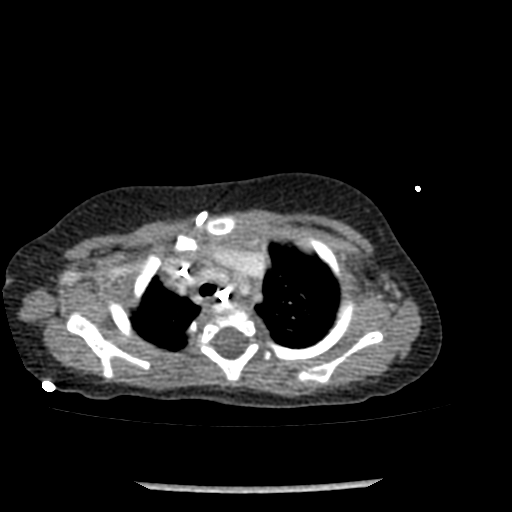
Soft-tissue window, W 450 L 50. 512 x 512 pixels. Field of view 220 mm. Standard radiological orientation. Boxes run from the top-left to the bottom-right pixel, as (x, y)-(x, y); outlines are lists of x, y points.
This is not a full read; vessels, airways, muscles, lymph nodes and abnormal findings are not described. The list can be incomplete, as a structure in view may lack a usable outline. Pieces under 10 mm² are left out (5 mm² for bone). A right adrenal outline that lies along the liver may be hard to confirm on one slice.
Pediatric CT, axial slice, girl, younger than 2 years, with intravenous and oral contrast.
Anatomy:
- Spinal canal: (209, 327)-(249, 359)
- Right lung: outline (155, 278) (163, 288) (180, 298) (186, 298) (198, 308) (197, 314) (183, 331) (185, 342) (176, 349) (163, 347) (146, 339) (138, 332) (133, 323) (144, 294)
- Left lung: outline (271, 244) (295, 248) (305, 255) (317, 257) (337, 282) (339, 300) (333, 321) (323, 336) (309, 345) (289, 347) (277, 342) (256, 310) (264, 299) (264, 279) (272, 266)
- Esophagus: (211, 284)-(236, 303)
- Skeleton: outline (75, 313) (94, 325) (104, 340) (110, 342) (118, 349) (132, 357) (148, 362) (148, 368) (145, 369) (123, 357) (112, 356) (109, 359) (112, 375) (110, 377) (104, 375) (104, 367) (101, 358) (93, 351) (80, 335) (71, 332) (67, 328) (67, 323) (70, 317); (110, 303)-(129, 335); (134, 256)-(160, 296); (178, 238)-(194, 249); outline (228, 303) (231, 304) (235, 310) (242, 311) (246, 315) (247, 319) (253, 323) (255, 331) (250, 336) (246, 335) (233, 325) (225, 325) (220, 327) (205, 344) (213, 349) (222, 358) (227, 360) (235, 360) (239, 358) (251, 344) (257, 345) (257, 349) (244, 364) (235, 380) (228, 379) (223, 369) (201, 350) (201, 336) (204, 332) (204, 328) (208, 324) (216, 326) (218, 324) (216, 321) (218, 318) (226, 318) (232, 313) (229, 309) (217, 311) (214, 306) (225, 305); (207, 218)-(234, 235); outline (350, 304) (352, 305) (351, 317) (345, 331) (339, 339) (325, 351) (313, 357) (305, 359) (288, 360) (277, 356) (271, 345) (272, 344) (291, 350) (301, 350) (315, 346) (322, 341) (335, 327) (340, 318) (343, 308); outline (373, 331) (378, 331) (382, 335) (382, 339) (377, 343) (366, 345) (347, 355) (333, 369) (325, 382) (321, 382) (315, 379) (301, 380) (299, 378) (301, 372) (307, 372) (316, 366) (321, 366) (323, 364) (329, 363) (341, 357) (350, 350) (361, 338) (369, 332); (310, 240)-(338, 272)
- Outer skin contour: outline (284, 172) (314, 173) (345, 182) (367, 196) (386, 219) (425, 280) (440, 319) (441, 340) (437, 355) (419, 377) (394, 392) (357, 403) (269, 409) (202, 400) (89, 398) (50, 389) (33, 375) (18, 349) (1, 302) (4, 282) (1, 275) (23, 246) (80, 203) (114, 188) (205, 184)